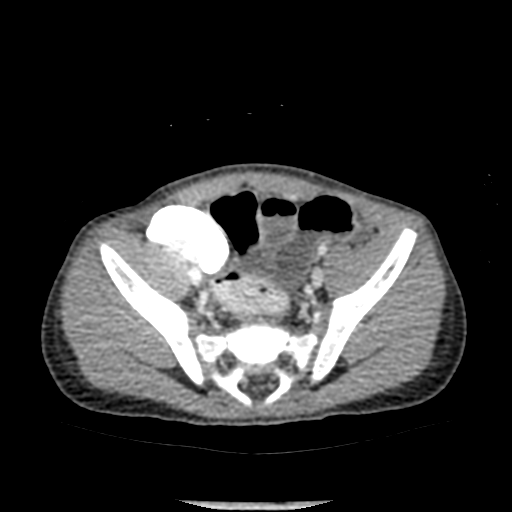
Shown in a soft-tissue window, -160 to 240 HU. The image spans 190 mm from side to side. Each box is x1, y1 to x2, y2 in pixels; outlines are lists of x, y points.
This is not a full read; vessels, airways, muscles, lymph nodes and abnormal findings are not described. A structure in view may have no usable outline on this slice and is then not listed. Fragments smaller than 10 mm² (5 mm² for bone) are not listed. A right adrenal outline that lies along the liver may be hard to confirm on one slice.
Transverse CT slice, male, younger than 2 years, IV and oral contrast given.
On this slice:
- Small bowel: outline [171, 204, 183, 204, 201, 210, 224, 236, 228, 244, 228, 253, 222, 266, 214, 273, 206, 274, 200, 269, 195, 253, 185, 241, 175, 240, 159, 244, 146, 236, 146, 226, 151, 215, 159, 208]; outline [320, 193, 335, 194, 353, 204, 367, 231, 361, 239, 353, 238, 322, 247, 298, 289, 289, 293, 251, 263, 266, 240, 261, 200, 272, 194, 303, 199]; area 14.1 cm²
- Large bowel: outline [241, 188, 252, 188, 259, 195, 259, 221, 262, 237, 257, 247, 245, 255, 237, 266, 231, 266, 229, 241, 208, 214, 206, 204, 214, 197]; area 3.8 cm²
- Rectum: outline [235, 272, 258, 274, 276, 285, 286, 294, 289, 300, 287, 311, 276, 316, 252, 317, 243, 316, 224, 308, 217, 297, 215, 285, 221, 277]; area 3.6 cm²
- Bone: outline [103, 244, 116, 252, 152, 289, 184, 312, 188, 325, 187, 336, 201, 368, 203, 377, 201, 383, 196, 383, 186, 373, 165, 338, 122, 295, 102, 260, 100, 249]; outline [253, 326, 277, 328, 291, 337, 297, 338, 305, 337, 311, 333, 316, 337, 316, 343, 302, 367, 298, 365, 296, 358, 288, 350, 282, 350, 273, 360, 264, 364, 244, 362, 227, 347, 211, 362, 205, 360, 199, 351, 196, 338, 201, 334, 209, 337, 225, 337, 245, 327]; x1=215 y1=368 x2=249 y2=403; x1=269 y1=374 x2=291 y2=401; outline [406, 228, 412, 230, 416, 236, 399, 274, 356, 324, 332, 367, 320, 379, 313, 378, 313, 368, 328, 329, 333, 302, 341, 296, 356, 291, 372, 277]
- Body surface (skin): outline [247, 163, 305, 169, 344, 186, 405, 204, 429, 221, 459, 286, 466, 318, 465, 343, 458, 366, 435, 395, 419, 404, 385, 412, 276, 425, 204, 426, 92, 411, 75, 403, 59, 388, 43, 356, 41, 326, 53, 281, 78, 232, 97, 216, 130, 204, 171, 181, 207, 169]